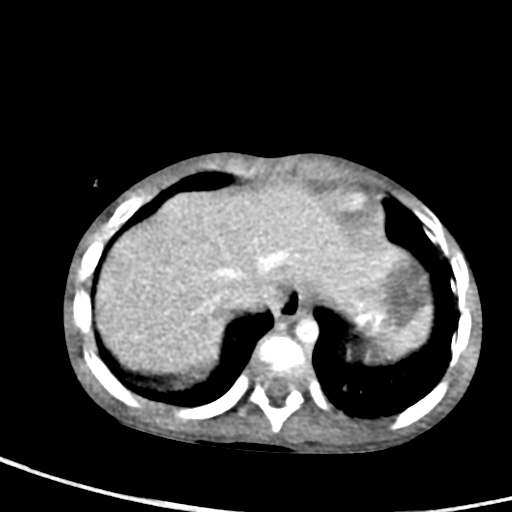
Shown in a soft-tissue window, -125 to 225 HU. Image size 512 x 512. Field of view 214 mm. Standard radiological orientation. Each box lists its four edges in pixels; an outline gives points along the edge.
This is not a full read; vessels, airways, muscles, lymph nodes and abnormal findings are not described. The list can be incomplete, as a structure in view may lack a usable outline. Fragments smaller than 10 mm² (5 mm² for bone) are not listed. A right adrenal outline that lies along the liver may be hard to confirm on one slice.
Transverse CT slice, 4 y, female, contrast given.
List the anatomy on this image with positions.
The liver is at outline (294, 183) (306, 186) (360, 247) (375, 251) (392, 244) (404, 253) (405, 261) (389, 275) (339, 301) (315, 293) (307, 283) (291, 280) (278, 288) (269, 305) (230, 313) (223, 325) (213, 368) (192, 387) (162, 392) (127, 380) (112, 361) (95, 317) (95, 294) (100, 272) (116, 241) (181, 193) (230, 198); 61.8 cm². Right lung at outline (204, 173) (225, 176) (229, 180) (226, 184) (213, 189) (191, 189) (177, 191) (166, 197) (151, 213) (138, 221) (129, 224) (129, 221) (137, 212) (153, 201) (161, 199) (166, 193) (183, 179) (196, 174); outline (261, 314) (268, 315) (271, 318) (271, 326) (256, 340) (246, 363) (229, 388) (211, 401) (196, 404) (187, 403) (189, 396) (199, 386) (205, 384) (229, 361) (227, 347) (234, 339) (230, 329) (233, 322) (241, 318); 6.2 cm². The spinal canal is at outline (275, 375) (284, 376) (289, 383) (288, 395) (286, 399) (280, 404) (275, 404) (271, 402) (266, 393) (266, 383) (272, 376). The esophagus is at outline (294, 282) (303, 284) (310, 290) (310, 311) (305, 316) (299, 319) (279, 320) (273, 314) (272, 302) (282, 287) (286, 284); 2.2 cm². The left lung is at outline (385, 201) (420, 226) (432, 251) (446, 267) (451, 307) (456, 315) (455, 327) (443, 371) (422, 397) (394, 413) (353, 415) (350, 413) (350, 399) (341, 407) (330, 400) (314, 367) (314, 349) (320, 337) (321, 320) (329, 324) (331, 351) (342, 365) (367, 371) (396, 368) (404, 378) (406, 373) (402, 366) (409, 368) (415, 358) (420, 361) (426, 350) (433, 349) (438, 327) (438, 300) (432, 274) (408, 247) (389, 237); 15.2 cm². The heart is at outline (332, 184) (357, 186) (378, 201) (383, 211) (383, 233) (385, 236) (385, 243) (381, 247) (367, 248) (362, 246) (327, 210) (321, 202) (318, 192); 4.9 cm². The stomach is at outline (375, 286) (383, 286) (385, 288) (391, 316) (391, 334) (377, 341) (374, 341) (365, 334) (350, 318) (342, 306) (347, 300); 3.3 cm². Spleen at outline (423, 304) (429, 304) (432, 307) (431, 328) (426, 341) (419, 347) (393, 360) (385, 363) (374, 362) (371, 356) (373, 346) (394, 335); 3.1 cm². Bones at left=74, top=291, right=90, bottom=331; left=80, top=238, right=101, bottom=279; outline (86, 353) (93, 354) (105, 366) (107, 370) (133, 398) (137, 404) (136, 405) (130, 405) (119, 399) (100, 382) (92, 372) (86, 361); left=104, top=197, right=141, bottom=237; outline (241, 376) (244, 376) (247, 379) (247, 386) (236, 402) (226, 410) (216, 415) (203, 418) (185, 418) (179, 415) (179, 413) (182, 410) (197, 408) (214, 402) (223, 396); outline (257, 386) (259, 386) (263, 390) (267, 398) (268, 405) (272, 408) (283, 408) (286, 405) (286, 400) (289, 395) (294, 390) (296, 390) (301, 395) (302, 401) (299, 406) (282, 422) (281, 426) (276, 431) (272, 428) (272, 424) (262, 408) (251, 399) (252, 394); outline (273, 336) (282, 336) (293, 341) (303, 353) (303, 363) (301, 365) (293, 367) (289, 371) (274, 370) (272, 368) (272, 365) (268, 361) (260, 357) (260, 347) (266, 340); left=310, top=381, right=325, bottom=407; outline (440, 384) (445, 385) (445, 391) (439, 401) (431, 409) (407, 425) (401, 427) (394, 426) (403, 412) (428, 395); outline (417, 213) (422, 214) (430, 220) (434, 218) (436, 219) (441, 228) (447, 246) (446, 252) (438, 241) (432, 240) (430, 238) (429, 233) (433, 235) (433, 230) (419, 217); outline (457, 254) (461, 256) (467, 270) (468, 281) (465, 292) (465, 306) (469, 312) (471, 325) (465, 348) (459, 354) (457, 360) (453, 364) (452, 342) (457, 336) (460, 318) (463, 313) (460, 308) (456, 277) (452, 268) (452, 259). The skin surface is at outline (222, 151) (268, 158) (321, 153) (355, 160) (403, 186) (450, 230) (460, 244) (477, 283) (483, 333) (479, 360) (468, 388) (451, 411) (435, 425) (406, 443) (359, 453) (298, 453) (277, 444) (261, 442) (230, 442) (212, 446) (167, 439) (123, 425) (86, 394) (70, 366) (62, 325) (66, 275) (80, 239) (102, 210) (137, 181) (175, 162).